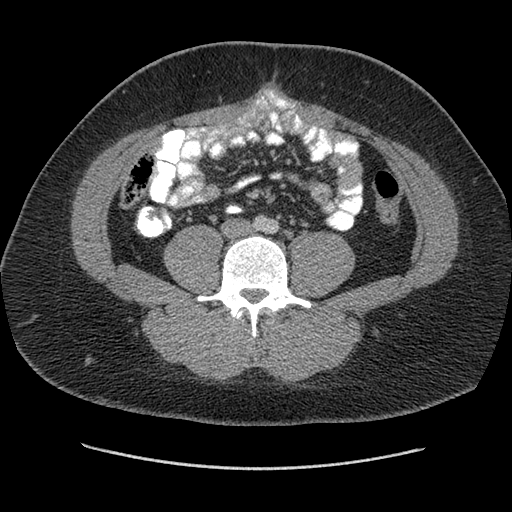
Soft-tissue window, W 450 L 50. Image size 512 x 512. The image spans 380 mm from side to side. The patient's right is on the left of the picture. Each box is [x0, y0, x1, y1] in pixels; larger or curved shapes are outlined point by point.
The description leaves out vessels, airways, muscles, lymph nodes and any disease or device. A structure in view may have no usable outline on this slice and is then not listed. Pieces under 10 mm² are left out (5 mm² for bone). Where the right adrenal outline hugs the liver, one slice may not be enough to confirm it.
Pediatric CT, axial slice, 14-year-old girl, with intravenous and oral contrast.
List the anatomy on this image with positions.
[{"structure": "large intestine", "location": ["outline 154,146 156,147 155,169 149,185 138,199 128,205 123,207 121,206 119,201 120,189 128,169 141,152", "[373, 169, 402, 226]"]},
{"structure": "small intestine", "location": ["outline 266,88 290,98 311,124 357,138 363,201 352,226 338,231 323,222 320,208 309,198 307,187 302,182 314,180 332,185 334,174 328,165 313,163 300,139 290,135 279,142 239,145 229,148 221,157 204,158 200,163 201,173 214,186 225,187 254,176 259,176 260,180 234,192 180,207 164,232 152,237 142,235 136,228 136,221 154,180 163,134 171,129 212,127 231,122 242,115", "[227, 205, 242, 215]"]},
{"structure": "skeleton", "location": ["outline 254,236 273,242 281,250 287,269 286,285 289,292 311,304 308,308 301,304 288,303 274,311 264,306 257,314 255,335 252,334 251,318 247,308 241,307 241,315 236,317 220,299 198,300 199,296 213,296 219,292 228,250 235,243 with a hole 259,287 269,293 257,303 252,304 240,295 242,288", "[273, 175, 278, 177]"]},
{"structure": "outer skin contour", "location": ["outline 234,40 331,46 359,52 391,66 416,82 442,106 494,177 510,219 510,293 491,354 474,387 465,395 418,413 357,423 218,425 134,413 80,399 43,379 20,353 1,293 0,259 24,201 44,165 83,117 134,72 180,50"]}]